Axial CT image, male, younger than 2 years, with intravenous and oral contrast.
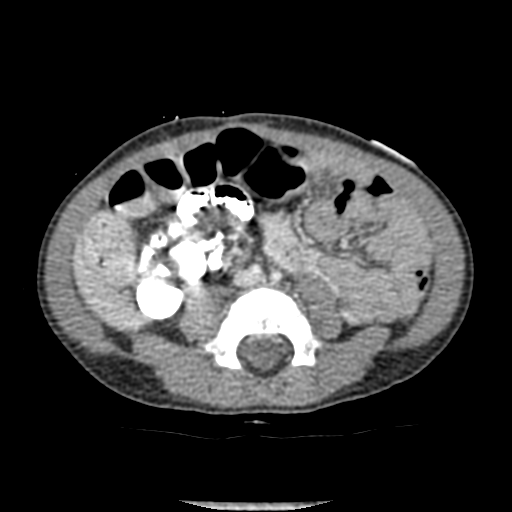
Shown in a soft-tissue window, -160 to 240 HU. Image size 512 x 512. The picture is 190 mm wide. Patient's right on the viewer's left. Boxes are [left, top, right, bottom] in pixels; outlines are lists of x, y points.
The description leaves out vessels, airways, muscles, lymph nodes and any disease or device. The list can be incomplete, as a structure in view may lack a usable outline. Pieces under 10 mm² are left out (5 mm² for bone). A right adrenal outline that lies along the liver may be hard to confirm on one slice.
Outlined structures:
The liver is at outline 80,232 84,233 92,260 105,284 142,317 144,324 141,327 129,331 112,328 101,321 84,302 72,272 72,255. The small intestine is at outline 225,181 240,186 253,202 253,215 248,226 253,243 251,258 239,267 204,279 173,314 162,319 150,318 140,310 135,291 144,244 186,191 205,189; outline 309,149 343,155 375,169 388,178 417,211 431,241 432,265 427,294 418,311 411,316 388,322 362,321 351,309 341,288 322,270 320,262 323,255 366,269 386,268 365,254 369,240 384,224 362,222 333,239 321,241 316,238 304,221 304,213 314,195 306,158. Large intestine: outline 229,126 242,126 269,143 296,148 296,162 307,172 305,186 297,194 278,202 259,198 241,181 230,177 203,187 187,188 173,202 129,221 134,236 134,277 125,288 112,288 97,265 86,234 88,221 104,207 107,188 129,167 151,158 180,153; outline 269,210 283,210 289,213 291,227 295,235 305,246 314,249 318,253 317,262 322,277 312,271 290,272 265,254 258,216 261,212. The bones are at outline 261,287 288,296 306,319 311,335 318,343 313,349 313,364 295,366 292,363 294,345 284,333 279,332 249,333 243,336 235,350 240,365 238,368 219,365 215,360 216,355 206,349 205,346 217,337 231,305 244,294. Skin surface at outline 257,114 292,115 326,122 380,142 419,167 451,202 469,239 473,281 463,320 446,347 412,377 373,395 318,411 280,416 213,415 162,409 132,401 89,374 61,344 44,316 36,291 35,274 46,228 60,203 76,184 136,135 180,118 233,119.